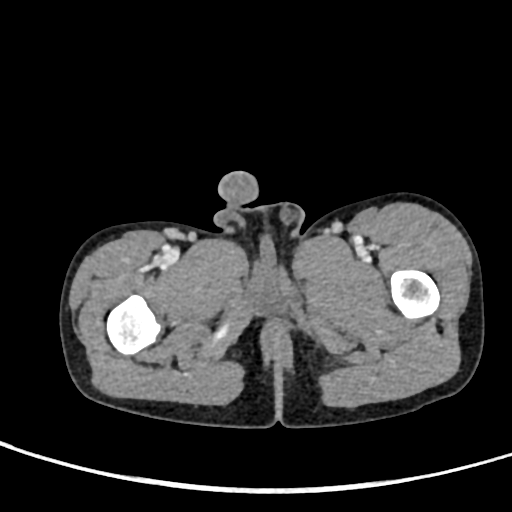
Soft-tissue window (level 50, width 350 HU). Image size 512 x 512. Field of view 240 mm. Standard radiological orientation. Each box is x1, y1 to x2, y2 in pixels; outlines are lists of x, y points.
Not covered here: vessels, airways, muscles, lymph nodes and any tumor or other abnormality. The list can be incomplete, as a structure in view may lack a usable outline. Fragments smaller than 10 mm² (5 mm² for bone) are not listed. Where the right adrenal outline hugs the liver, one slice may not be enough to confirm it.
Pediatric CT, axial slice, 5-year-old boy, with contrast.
Structures:
| Label | Position |
|---|---|
| Gonads (testes) | x1=214 y1=209 x2=236 y2=226; x1=280 y1=202 x2=303 y2=221 |
| Right proximal femur | outline [133, 294, 139, 295, 145, 300, 159, 326, 159, 332, 152, 342, 134, 353, 124, 354, 111, 342, 107, 332, 107, 320, 111, 311] |
| Left proximal femur | outline [399, 270, 417, 270, 427, 274, 431, 278, 439, 293, 439, 303, 432, 313, 422, 317, 408, 318, 395, 304, 391, 292, 391, 276, 394, 272] |
| Skin surface | outline [234, 173, 250, 176, 266, 199, 296, 202, 310, 216, 395, 192, 420, 194, 448, 209, 462, 224, 475, 247, 483, 286, 483, 346, 475, 371, 467, 383, 454, 394, 405, 415, 364, 425, 321, 430, 275, 427, 218, 431, 183, 427, 116, 411, 86, 397, 69, 374, 59, 330, 62, 286, 74, 255, 91, 236, 118, 224, 168, 221, 203, 226, 209, 223, 218, 210, 222, 182] |